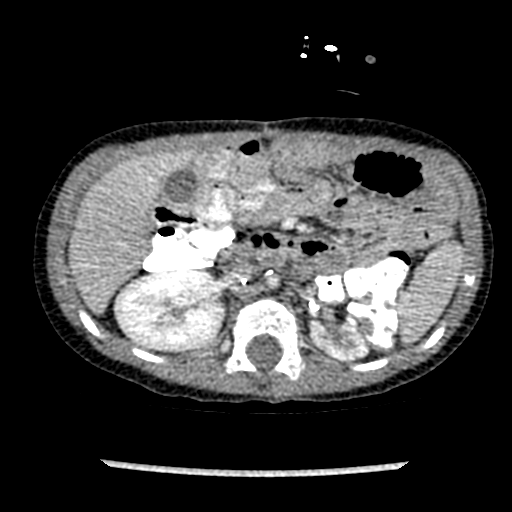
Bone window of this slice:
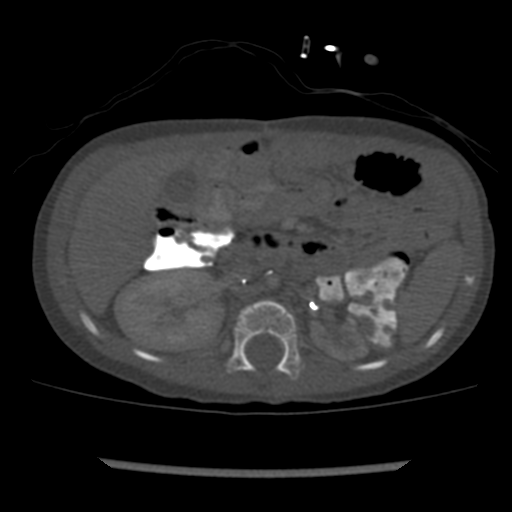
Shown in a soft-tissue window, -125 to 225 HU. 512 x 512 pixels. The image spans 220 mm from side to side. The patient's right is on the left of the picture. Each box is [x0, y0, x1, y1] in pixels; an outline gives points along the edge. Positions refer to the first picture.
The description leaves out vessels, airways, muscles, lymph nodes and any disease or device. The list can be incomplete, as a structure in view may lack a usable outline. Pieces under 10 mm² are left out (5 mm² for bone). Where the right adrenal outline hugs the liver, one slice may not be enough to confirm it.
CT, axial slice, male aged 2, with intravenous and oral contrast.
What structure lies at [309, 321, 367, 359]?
Left kidney.
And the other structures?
- Liver: outline 179,150 188,150 192,155 184,165 170,168 157,188 152,205 152,239 141,264 119,281 98,312 93,311 78,290 70,264 72,233 80,205 92,187 119,164 138,156
- Right kidney: outline 190,269 205,272 212,280 210,286 191,293 191,300 199,304 217,304 223,309 213,337 202,345 184,350 153,349 131,339 116,316 116,301 120,293 146,276
- Large bowel: outline 157,202 177,208 213,226 232,225 235,228 233,241 218,250 215,261 209,267 175,267 145,271 143,263 153,247 156,233 154,204; outline 389,256 403,261 408,272 396,293 397,337 393,347 384,352 374,347 349,321 348,304 345,301 321,303 318,300 312,278 331,272 373,266
- Gallbladder: [163, 169, 198, 204]
- Small bowel: outline 258,135 363,140 411,152 438,170 457,192 455,228 447,237 421,247 394,249 360,265 302,277 274,265 253,273 227,268 219,257 236,243 237,231 241,228 289,235 316,235 343,246 366,246 381,241 378,237 339,233 300,215 289,215 255,226 214,221 193,211 191,208 202,183 190,168 192,158 203,150
- Vertebral canal: [246, 335, 283, 368]
- Spleen: outline 450,240 462,245 459,269 451,293 433,323 416,339 405,342 402,340 400,331 400,297 410,286 414,271 424,258 435,248
- Bone: [80, 312, 99, 335]; [133, 348, 162, 362]; outline 268,299 281,304 294,317 297,350 301,360 299,373 295,379 276,370 275,367 282,358 284,349 279,339 267,332 254,335 245,346 244,352 255,368 254,371 227,371 226,364 234,348 234,327 240,311 255,302; [354, 359, 387, 371]; [424, 327, 443, 348]
- Body surface (skin): outline 304,116 376,118 423,130 454,148 477,177 485,197 493,239 491,282 475,325 445,360 414,381 361,399 330,403 214,404 148,391 91,364 59,336 42,307 36,289 34,237 48,193 63,168 80,149 103,134 146,122 272,120